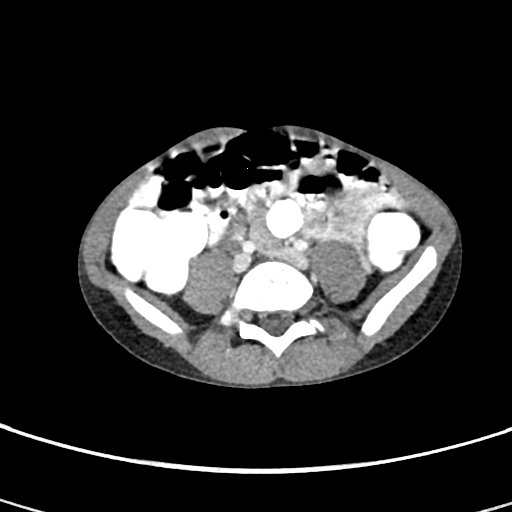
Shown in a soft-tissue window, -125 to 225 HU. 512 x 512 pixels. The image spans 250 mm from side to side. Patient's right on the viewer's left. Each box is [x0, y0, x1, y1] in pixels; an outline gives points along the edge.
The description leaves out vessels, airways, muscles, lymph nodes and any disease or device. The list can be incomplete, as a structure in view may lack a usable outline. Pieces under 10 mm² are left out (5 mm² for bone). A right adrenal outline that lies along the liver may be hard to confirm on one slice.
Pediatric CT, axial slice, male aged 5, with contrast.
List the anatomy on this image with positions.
[{"structure": "small intestine", "location": ["outline 247,132 306,136 336,148 331,168 301,172 295,188 278,196 269,206 264,220 269,232 281,242 278,245 266,248 253,240 246,240 235,252 229,253 222,247 208,247 209,225 194,209 192,179 159,162 190,146", "outline 384,176 404,198 409,210 385,206 369,219 364,241 367,260 373,268 370,275 364,269 356,248 350,242 337,238 313,241 298,234 308,219 325,212 339,197 357,190 379,187"], "area": "36.4 cm²"},
{"structure": "large intestine", "location": ["outline 156,165 190,179 192,208 208,227 205,247 191,257 182,289 172,294 154,291 142,281 127,280 111,259 111,239 118,215 145,174", "outline 344,147 361,153 379,167 383,174 380,184 344,192 325,210 310,216 292,235 284,238 275,236 266,223 266,216 274,201 291,194 296,189 302,173 331,170 336,150", "outline 388,207 400,210 413,218 419,228 420,238 416,247 405,255 397,267 389,271 381,271 368,258 367,228 371,219 380,210"], "area": "37.8 cm²"},
{"structure": "bones", "location": ["outline 126,290 130,290 159,310 175,323 181,331 170,333 151,322 136,310 131,304 126,296", "[220, 311, 234, 325]", "outline 266,262 287,264 305,277 312,292 302,305 292,310 262,311 249,308 238,309 234,306 236,292 244,277 256,266", "outline 310,320 315,320 323,329 321,330 316,327 313,333 296,337 278,356 260,340 254,338 243,338 239,333 240,322 243,322 246,324 252,324 257,326 271,336 279,337 283,335 291,325 301,321 309,323", "outline 428,247 432,247 435,251 435,266 398,302 376,331 370,335 366,334 362,330 362,326 374,306 411,271"]},
{"structure": "skin surface", "location": ["outline 260,126 303,126 330,134 358,152 406,170 426,184 451,211 461,236 461,271 457,288 433,330 400,357 370,371 325,383 259,389 224,387 179,377 145,363 117,343 94,318 80,286 78,250 86,225 102,199 133,170 197,132 208,128"]}]